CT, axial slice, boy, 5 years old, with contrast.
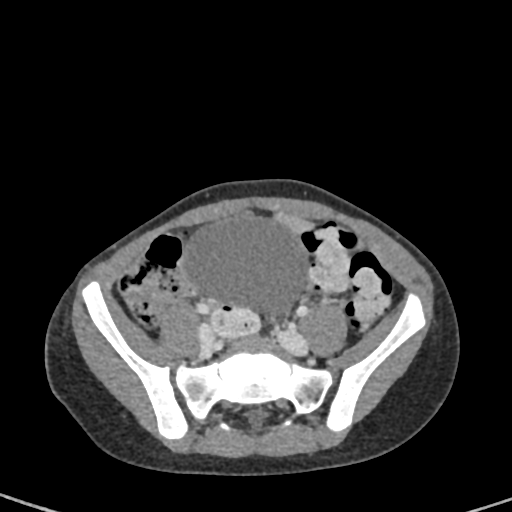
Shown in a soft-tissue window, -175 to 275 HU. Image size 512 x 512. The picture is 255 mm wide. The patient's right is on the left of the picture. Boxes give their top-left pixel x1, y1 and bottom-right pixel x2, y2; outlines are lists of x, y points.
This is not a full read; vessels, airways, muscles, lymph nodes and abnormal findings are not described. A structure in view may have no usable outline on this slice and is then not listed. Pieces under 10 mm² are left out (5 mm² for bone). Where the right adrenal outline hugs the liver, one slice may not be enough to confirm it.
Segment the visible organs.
Small intestine: x1=179 y1=229 x2=189 y2=238; outline [275, 212, 284, 212, 303, 220, 312, 222, 314, 223, 314, 225, 310, 228, 303, 229, 295, 234, 288, 226, 275, 220, 272, 217]. Large intestine: outline [166, 233, 181, 238, 182, 261, 197, 294, 166, 307, 159, 316, 157, 327, 147, 329, 130, 312, 118, 290, 118, 280, 157, 235]; x1=210 y1=303 x2=260 y2=342; outline [328, 219, 352, 229, 391, 274, 393, 291, 389, 306, 369, 328, 356, 330, 346, 316, 345, 308, 353, 295, 351, 290, 323, 293, 307, 287, 308, 265, 300, 234]. Urinary bladder: outline [238, 216, 263, 218, 284, 226, 301, 249, 306, 266, 305, 277, 292, 308, 283, 315, 269, 315, 237, 301, 207, 295, 198, 289, 190, 276, 184, 262, 184, 250, 193, 234, 204, 226]. Bones: outline [94, 281, 98, 283, 107, 310, 130, 349, 151, 364, 169, 368, 169, 382, 173, 395, 187, 425, 185, 433, 180, 438, 170, 439, 160, 433, 152, 403, 142, 381, 91, 318, 82, 291]; outline [238, 353, 269, 353, 290, 366, 295, 364, 311, 370, 324, 370, 331, 376, 331, 383, 320, 404, 306, 413, 298, 413, 293, 402, 284, 397, 258, 403, 219, 399, 203, 418, 196, 417, 176, 382, 178, 368, 182, 365, 186, 368, 208, 366]; x1=222 y1=424 x2=227 y2=428; outline [410, 294, 416, 296, 420, 301, 425, 321, 423, 326, 392, 351, 368, 376, 355, 402, 351, 422, 341, 430, 331, 429, 327, 425, 328, 416, 344, 371, 366, 358, 387, 337, 399, 319]. Skin surface at outline [273, 178, 306, 182, 339, 196, 393, 228, 432, 263, 451, 298, 459, 334, 457, 368, 444, 401, 418, 432, 394, 449, 365, 461, 322, 470, 268, 476, 175, 474, 144, 469, 108, 455, 81, 429, 48, 382, 45, 338, 60, 298, 90, 259, 182, 198, 219, 183].